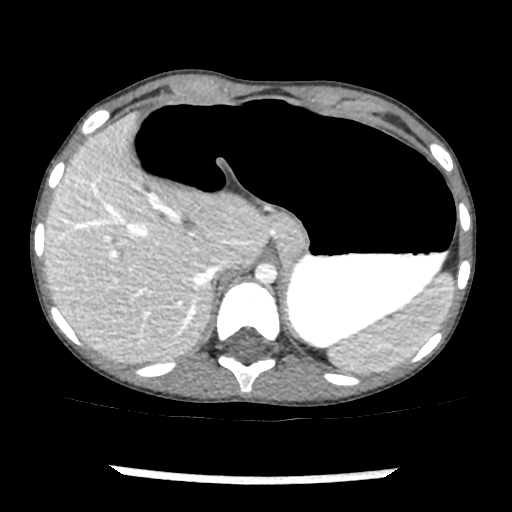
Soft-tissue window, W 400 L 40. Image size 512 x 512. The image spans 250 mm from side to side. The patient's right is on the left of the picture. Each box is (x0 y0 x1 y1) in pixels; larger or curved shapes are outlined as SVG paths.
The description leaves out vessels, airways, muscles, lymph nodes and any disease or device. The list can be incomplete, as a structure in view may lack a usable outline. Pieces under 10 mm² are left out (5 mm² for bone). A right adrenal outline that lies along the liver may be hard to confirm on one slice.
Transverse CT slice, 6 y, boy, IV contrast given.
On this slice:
The liver is at outline M141 110L143 112L131 132L130 149L133 161L143 175L205 195L226 191L236 194L261 213L269 232L262 249L248 265L224 269L211 277L209 317L200 336L188 350L163 361L127 363L107 358L91 348L61 313L48 285L44 242L54 196L74 156L103 129Z; about 80.3 cm² on this slice. Stomach: outline M260 96L292 98L323 112L362 120L400 138L440 169L455 196L456 234L434 276L403 306L328 347H316L299 336L286 311L290 275L305 246L304 232L298 221L290 213L248 194L229 173L226 175V187L217 193H204L149 177L138 166L132 150L136 126L148 111L159 105L227 102Z; about 104.6 cm² on this slice. Right adrenal gland: (212 281 216 302). Spinal canal: (230 328 263 360). Pancreas at outline M270 212H282L290 216L298 224L303 234L302 249L286 274L283 271L276 249V233L267 220V215Z; about 3.3 cm² on this slice. The spleen is at outline M443 272H449L453 279L449 308L436 331L414 354L389 369L374 373L346 371L330 361L328 351L331 348L404 308Z; about 13.4 cm² on this slice. Skeleton: (34 224 44 255); (49 163 64 187); outline M53 308H56L58 310L73 330L79 342L78 344L71 340L55 322L51 312Z; (82 110 108 133); (137 362 174 376); outline M244 282L257 284L264 288L273 298L278 316V331L273 339L266 338L251 325H243L226 338H220L217 319L223 299L231 288Z; outline M221 357L232 358L246 367L261 360L268 359H272L274 361V364L272 367L260 372L255 377L251 383V388L249 391H243L235 375L218 361Z; (325 373 358 385); outline M437 333L440 334L441 337L434 348L423 357L413 361L412 360L419 350Z; (430 144 452 170); (457 261 469 288); (459 204 470 230). Outer skin contour: outline M180 69L208 70L262 82L325 80L361 86L407 106L443 138L458 162L471 199L475 222V264L457 325L443 348L423 368L379 392L334 405L284 407L238 402L190 403L149 395L117 383L84 364L59 339L40 305L30 261L32 215L46 169L72 128L92 106L140 80Z.